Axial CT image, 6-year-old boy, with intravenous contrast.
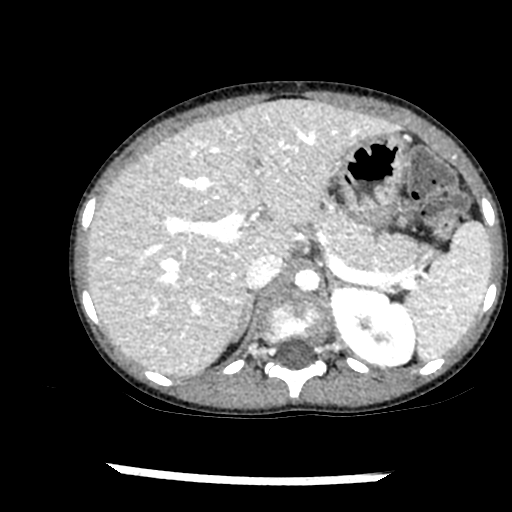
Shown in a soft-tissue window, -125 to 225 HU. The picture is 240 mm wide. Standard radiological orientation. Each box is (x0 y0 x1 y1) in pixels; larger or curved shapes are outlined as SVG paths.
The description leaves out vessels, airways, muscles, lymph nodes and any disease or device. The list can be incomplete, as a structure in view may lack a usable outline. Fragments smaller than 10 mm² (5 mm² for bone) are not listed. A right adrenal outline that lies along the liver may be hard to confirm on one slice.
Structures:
The spinal canal is at (274 340 316 370). Liver: outline M277 99L326 102L377 116L402 128L365 137L341 155L329 174L303 236L288 258L268 252L248 264L238 318L222 352L195 375H161L122 352L94 309L87 275L94 215L112 181L143 152L198 122L244 106Z. The spleen is at outline M469 221L479 222L489 237L491 263L485 295L473 323L461 340L446 353L421 361L416 352L414 321L404 303L405 298L427 274L432 263L450 251L454 233Z. The stomach is at outline M390 133H398L404 137L409 155L393 219L382 227H373L358 221L349 212L332 173L352 146L372 136Z. The pancreas is at outline M319 208L345 215L375 231L409 234L442 253L395 275L351 269L334 253L324 234L310 224Z. The small intestine is at (392 197 418 227). The large intestine is at outline M416 144H422L440 156L457 175V185L471 198L468 208L459 219L457 228L446 241L437 239L431 233L420 216L419 202L413 199L406 189L405 176L411 149Z. Right adrenal gland: outline M250 291L253 293V305L249 322L241 337L236 342L231 343L239 320L245 295L247 292Z. The left kidney is at outline M338 286L376 290L385 294L390 303L396 302L407 311L415 331L413 351L408 361L397 366H376L363 361L347 347L331 310L332 291Z. Bones at (82 201 94 226); (83 293 96 320); (147 372 169 385); (225 360 242 373); outline M318 361L324 364V371L319 375H315L308 378L304 382L296 396L291 395L288 385L282 379L270 376L265 369L269 363H272L290 370H299L306 368Z; outline M279 309L283 310L292 317L300 320H304L311 312L313 316L302 331L298 333H292L283 337H275V312Z; (348 358 366 371); (421 359 442 373); (482 200 493 223); (484 286 495 308). Skin surface: outline M277 80L346 83L406 100L436 119L463 143L493 188L510 233V285L487 337L472 358L448 380L419 397L374 413L353 416L301 411L251 418L205 415L160 401L130 385L103 359L83 326L70 286V234L78 204L105 160L144 123L180 102L231 85Z.